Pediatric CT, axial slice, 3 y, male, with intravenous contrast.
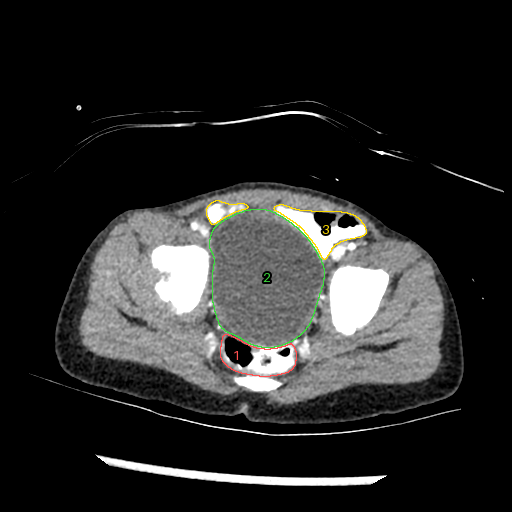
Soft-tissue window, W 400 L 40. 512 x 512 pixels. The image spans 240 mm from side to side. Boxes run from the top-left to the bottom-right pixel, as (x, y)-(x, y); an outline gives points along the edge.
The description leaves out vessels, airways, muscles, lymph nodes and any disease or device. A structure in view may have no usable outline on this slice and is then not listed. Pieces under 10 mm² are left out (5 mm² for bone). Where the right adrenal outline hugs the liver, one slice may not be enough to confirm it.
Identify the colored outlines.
1: rectum
2: urinary bladder
3: small intestine
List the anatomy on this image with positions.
- Small intestine: outline (215, 200) (219, 200) (229, 204) (244, 203) (248, 207) (236, 211) (224, 217) (216, 223) (211, 224) (206, 215) (206, 208) (211, 202); outline (279, 204) (300, 210) (341, 211) (350, 213) (361, 220) (365, 226) (366, 233) (360, 237) (347, 239) (336, 244) (327, 257) (323, 259) (304, 231) (294, 222) (274, 210) (274, 206)
- Urinary bladder: outline (250, 209) (270, 210) (291, 222) (310, 241) (324, 268) (323, 285) (309, 325) (292, 341) (274, 347) (253, 345) (225, 331) (218, 323) (212, 302) (214, 258) (209, 248) (211, 232) (224, 219)
- Rectum: (220, 334)-(296, 376)
- Bones: outline (161, 245) (191, 246) (202, 251) (206, 256) (208, 272) (205, 286) (199, 301) (188, 312) (177, 313) (172, 308) (171, 302) (162, 300) (155, 290) (155, 285) (162, 277) (166, 280) (169, 276) (167, 272) (161, 272) (155, 268) (151, 261) (153, 250); (234, 377)-(280, 391); outline (346, 266) (382, 269) (388, 275) (388, 283) (375, 313) (366, 324) (349, 335) (335, 328) (331, 318) (329, 300) (331, 279) (336, 272)
- Skin surface: outline (245, 182) (290, 184) (334, 196) (409, 238) (431, 257) (453, 299) (461, 333) (462, 373) (451, 394) (430, 405) (350, 423) (273, 425) (236, 417) (202, 415) (131, 397) (88, 385) (65, 371) (55, 346) (58, 316) (74, 272) (95, 237) (116, 217) (130, 210) (168, 204)